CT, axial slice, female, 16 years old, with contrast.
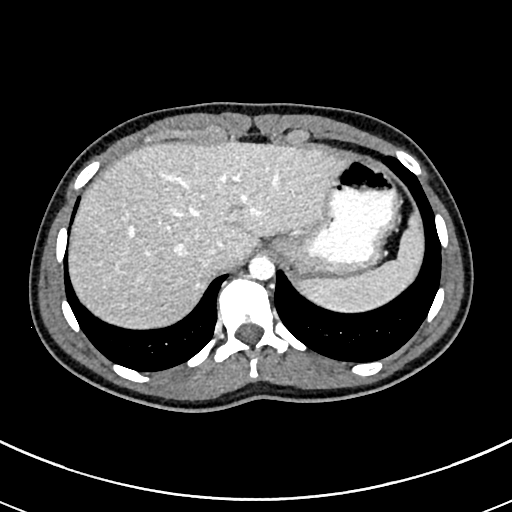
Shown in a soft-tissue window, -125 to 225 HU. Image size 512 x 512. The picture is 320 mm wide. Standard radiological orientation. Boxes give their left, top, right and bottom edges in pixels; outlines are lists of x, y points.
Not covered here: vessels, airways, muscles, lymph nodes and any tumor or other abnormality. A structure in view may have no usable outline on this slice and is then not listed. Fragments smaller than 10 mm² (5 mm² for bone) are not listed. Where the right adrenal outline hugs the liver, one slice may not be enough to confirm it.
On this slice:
Spinal canal at outline (244, 324) (256, 324) (263, 328) (262, 335) (253, 345) (249, 345) (236, 338) (235, 336) (236, 330). Right lung: outline (217, 278) (222, 278) (222, 281) (215, 296) (215, 323) (209, 340) (188, 359) (151, 371) (133, 369) (107, 357) (80, 326) (66, 294) (69, 283) (77, 301) (94, 318) (110, 326) (124, 330) (161, 330) (183, 320). Left lung: outline (387, 157) (397, 160) (417, 179) (431, 208) (439, 241) (437, 290) (419, 326) (394, 351) (371, 361) (336, 359) (309, 347) (284, 324) (274, 299) (276, 277) (281, 272) (300, 296) (319, 308) (338, 314) (362, 314) (381, 308) (414, 283) (426, 252) (424, 221) (408, 186) (384, 162). The liver is at outline (220, 143) (282, 146) (336, 155) (351, 161) (331, 181) (317, 225) (260, 236) (245, 262) (215, 274) (192, 308) (178, 321) (162, 327) (138, 329) (116, 325) (91, 312) (79, 299) (69, 272) (70, 235) (80, 201) (88, 188) (111, 165) (138, 149) (160, 144) (204, 147). The spleen is at outline (412, 212) (419, 215) (422, 224) (422, 259) (414, 279) (390, 300) (364, 311) (340, 312) (312, 302) (298, 290) (297, 284) (302, 279) (355, 276) (395, 259). The stomach is at outline (357, 160) (365, 160) (384, 170) (399, 193) (397, 220) (386, 237) (380, 263) (373, 269) (347, 276) (292, 277) (287, 263) (269, 247) (269, 240) (275, 234) (318, 226) (332, 182) (345, 167). The skeleton is at outline (62, 228) (65, 229) (67, 238) (63, 256) (61, 260) (58, 261) (56, 257) (56, 242) (57, 236); left=62, top=301, right=78, bottom=331; outline (94, 162) (97, 162) (99, 164) (95, 173) (82, 186) (76, 188) (74, 184) (79, 174) (87, 166); outline (115, 365) (133, 370) (148, 379) (146, 381) (136, 382) (124, 378) (114, 370) (113, 367); outline (212, 340) (214, 340) (214, 342) (205, 359) (195, 366) (190, 366) (188, 364) (188, 361); outline (238, 279) (246, 279) (263, 287) (267, 293) (272, 313) (274, 335) (280, 339) (283, 338) (275, 330) (277, 324) (280, 323) (305, 347) (303, 350) (296, 349) (289, 343) (282, 352) (269, 344) (256, 347) (264, 334) (264, 329) (256, 323) (249, 322) (240, 324) (234, 332) (234, 337) (248, 348) (238, 350) (221, 361) (215, 360) (217, 349) (228, 340) (226, 327) (220, 319) (219, 298) (224, 288); left=249, top=359, right=257, bottom=377; outline (375, 362) (379, 362) (381, 364) (381, 367) (374, 374) (363, 376) (355, 373) (352, 370) (354, 366) (359, 364); outline (399, 151) (409, 155) (416, 161) (420, 168) (420, 172) (418, 174) (410, 170) (402, 163) (396, 154); outline (439, 289) (443, 290) (443, 301) (437, 313) (429, 321) (428, 313); outline (437, 215) (439, 215) (443, 219) (446, 226) (448, 240) (445, 246) (440, 241) (436, 229). The outer skin contour is at outline (207, 102) (288, 102) (352, 110) (393, 126) (423, 151) (457, 206) (473, 264) (473, 289) (467, 315) (455, 338) (438, 357) (406, 379) (358, 397) (316, 403) (260, 399) (200, 413) (159, 409) (118, 397) (84, 381) (54, 358) (40, 339) (32, 320) (28, 279) (36, 236) (60, 180) (88, 146) (119, 124) (155, 110).